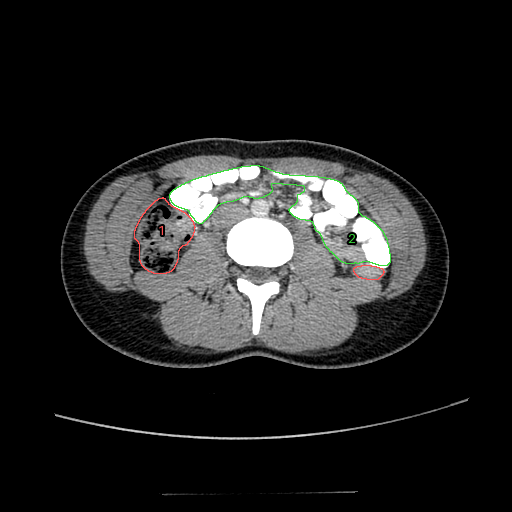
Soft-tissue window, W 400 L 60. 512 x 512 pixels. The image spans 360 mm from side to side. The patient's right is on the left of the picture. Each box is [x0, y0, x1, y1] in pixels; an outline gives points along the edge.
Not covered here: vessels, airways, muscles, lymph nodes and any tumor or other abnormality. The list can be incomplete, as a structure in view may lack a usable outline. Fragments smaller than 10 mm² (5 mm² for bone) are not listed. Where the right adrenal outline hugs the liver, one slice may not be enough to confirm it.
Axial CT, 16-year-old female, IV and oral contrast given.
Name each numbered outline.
1: large intestine
2: small intestine
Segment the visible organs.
Small intestine: outline 250,165 283,174 325,177 342,183 357,200 358,211 383,231 390,262 378,265 368,261 340,261 325,246 311,221 299,219 289,212 297,194 304,190 302,185 272,183 269,194 259,198 244,196 221,203 202,223 196,222 186,209 174,205 169,198 173,189 192,179
Large intestine: outline 162,197 172,206 185,212 195,227 190,240 179,249 174,268 166,273 153,273 145,269 140,263 139,244 134,238 134,230 145,210 155,200; outline 361,265 376,266 382,268 384,272 378,279 361,278 358,277 353,271 354,267
Skeleton: outline 246,218 271,219 287,228 293,242 291,257 281,265 273,267 242,265 235,261 226,249 227,235 237,223; outline 239,278 243,278 258,287 269,281 276,281 279,284 279,290 277,293 272,294 264,304 261,315 260,328 256,334 252,332 251,302 248,296 238,289 237,280
Outer skin contour: outline 200,138 310,140 332,144 378,162 413,185 437,215 449,254 445,294 426,330 391,355 362,365 336,369 305,367 257,355 206,367 168,367 125,355 94,336 75,313 62,280 60,252 72,211 83,194 116,166 163,146